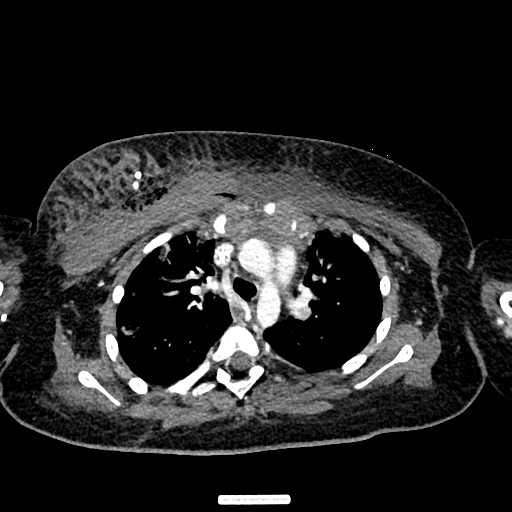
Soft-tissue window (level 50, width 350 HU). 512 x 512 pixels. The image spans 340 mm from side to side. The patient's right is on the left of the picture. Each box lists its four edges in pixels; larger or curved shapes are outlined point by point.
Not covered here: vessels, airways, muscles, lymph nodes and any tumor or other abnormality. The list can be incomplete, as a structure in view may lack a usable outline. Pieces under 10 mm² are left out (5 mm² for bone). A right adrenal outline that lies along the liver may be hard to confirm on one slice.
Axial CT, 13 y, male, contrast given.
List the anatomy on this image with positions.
Vertebral canal: outline (237, 353) (243, 353) (248, 356) (249, 364) (247, 368) (243, 370) (237, 370) (232, 366) (232, 357)
Right lung: outline (190, 235) (194, 236) (196, 246) (206, 242) (213, 245) (208, 263) (212, 271) (207, 273) (195, 265) (182, 278) (172, 281) (192, 283) (189, 293) (193, 298) (187, 304) (188, 310) (192, 307) (201, 310) (204, 297) (211, 294) (227, 303) (231, 321) (194, 369) (169, 383) (153, 383) (135, 373) (124, 360) (118, 345) (118, 333) (132, 336) (136, 330) (124, 325) (119, 327) (116, 315) (128, 292) (128, 279) (142, 261) (155, 253) (157, 260) (169, 264) (171, 241) (184, 236) (190, 243) with a hole (173, 289) (179, 293) (174, 296) (163, 294)
Left lung: outline (326, 230) (335, 237) (347, 236) (371, 262) (379, 280) (381, 315) (372, 336) (356, 354) (335, 367) (309, 371) (278, 354) (264, 338) (264, 332) (288, 317) (304, 321) (311, 315) (310, 303) (316, 296) (304, 282) (308, 268) (307, 251) (317, 233)
Thymus: outline (259, 224) (276, 224) (284, 226) (288, 228) (301, 242) (299, 244) (287, 243) (280, 247) (273, 248) (268, 241) (262, 237) (252, 236) (245, 239) (240, 239) (238, 237) (238, 233) (240, 231)
Esophagus: left=230, top=306, right=244, bottom=323
Bone: outline (81, 371) (88, 372) (114, 399) (119, 402) (119, 404) (115, 404) (97, 388) (85, 386) (78, 378) (78, 375); outline (109, 334) (114, 337) (117, 343) (117, 354) (114, 360) (109, 356) (105, 344) (106, 336); left=112, top=286, right=123, bottom=302; left=129, top=377, right=146, bottom=393; outline (165, 233) (170, 234) (169, 238) (166, 241) (149, 251) (144, 252) (143, 250) (147, 244) (153, 239); outline (206, 362) (208, 363) (206, 371) (186, 390) (184, 394) (175, 391) (173, 392) (169, 389) (170, 387) (196, 371); left=192, top=384, right=213, bottom=395; outline (235, 326) (242, 327) (250, 333) (256, 343) (257, 353) (255, 355) (250, 355) (240, 349) (236, 349) (228, 357) (218, 360) (214, 359) (212, 355) (218, 350) (222, 337) (230, 328); left=214, top=215, right=225, bottom=233; outline (254, 366) (261, 367) (263, 371) (240, 398) (224, 383) (220, 382) (217, 379) (219, 368) (229, 375) (229, 381) (231, 383) (247, 381) (251, 377) (249, 372) (251, 368); left=265, top=204, right=274, bottom=213; outline (358, 355) (364, 355) (366, 357) (363, 363) (353, 371) (345, 373) (343, 369) (344, 364); left=353, top=234, right=368, bottom=250; outline (406, 344) (409, 345) (412, 349) (412, 354) (409, 359) (406, 361) (396, 362) (388, 366) (364, 386) (359, 388) (355, 386) (392, 361); outline (387, 317) (390, 319) (390, 326) (386, 335) (379, 342) (377, 340) (376, 331) (380, 323); left=380, top=276, right=390, bottom=295; left=500, top=291, right=510, bottom=317
Body surface (skin): outline (180, 130) (297, 136) (360, 148) (403, 166) (431, 184) (455, 207) (476, 240) (510, 238) (510, 399) (486, 387) (463, 411) (429, 427) (392, 431) (346, 443) (231, 455) (94, 449) (55, 439) (17, 421) (0, 404) (1, 214) (32, 217) (58, 174) (77, 157) (97, 146) (141, 134)